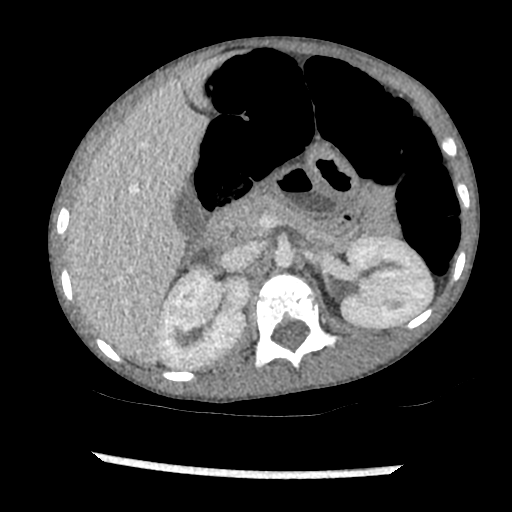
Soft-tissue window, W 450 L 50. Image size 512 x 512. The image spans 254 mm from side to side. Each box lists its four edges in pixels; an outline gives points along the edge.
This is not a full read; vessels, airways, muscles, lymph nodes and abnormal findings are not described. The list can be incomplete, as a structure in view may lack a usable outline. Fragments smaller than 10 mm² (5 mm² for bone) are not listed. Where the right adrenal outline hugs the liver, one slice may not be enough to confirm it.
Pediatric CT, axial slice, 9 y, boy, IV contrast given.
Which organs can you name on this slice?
Liver, right kidney, gallbladder, duodenum, large intestine, pancreas, stomach, spinal canal, small intestine and left kidney.
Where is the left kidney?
Outline (372, 235) (389, 236) (405, 243) (423, 261) (433, 283) (433, 298) (428, 306) (396, 327) (356, 327) (348, 323) (340, 311) (341, 301) (358, 291) (362, 277) (393, 264) (385, 262) (363, 271) (357, 271) (350, 265) (347, 252) (351, 244) (359, 237).
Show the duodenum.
Outline (199, 239) (206, 239) (221, 250) (218, 262) (223, 271) (219, 275) (214, 275) (204, 267) (187, 268) (184, 265) (184, 257) (187, 245) (191, 241).
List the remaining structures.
- Liver: outline (241, 48) (245, 49) (221, 59) (208, 73) (201, 88) (211, 108) (191, 169) (169, 207) (171, 219) (183, 241) (180, 267) (161, 299) (154, 321) (152, 347) (157, 362) (152, 367) (139, 365) (121, 355) (98, 333) (74, 293) (66, 254) (72, 209) (97, 152) (119, 123) (147, 95) (188, 68) (218, 54)
- Right kidney: outline (198, 268) (207, 271) (216, 281) (230, 274) (240, 274) (248, 280) (250, 295) (242, 308) (246, 326) (233, 349) (214, 366) (202, 370) (172, 371) (160, 363) (156, 354) (160, 311) (173, 284) (187, 272)
- Gallbladder: outline (183, 188) (186, 188) (189, 191) (195, 200) (199, 210) (201, 220) (201, 233) (199, 237) (194, 239) (188, 239) (184, 237) (172, 214) (173, 202) (178, 193)
- Large intestine: outline (262, 46) (342, 58) (415, 102) (437, 136) (462, 206) (462, 241) (446, 276) (432, 275) (424, 260) (402, 238) (394, 209) (394, 186) (361, 180) (339, 152) (320, 141) (276, 170) (243, 199) (204, 217) (188, 185) (200, 140) (212, 112) (212, 104) (203, 87) (211, 72) (224, 59)
- Pancreas: outline (255, 197) (265, 197) (276, 201) (320, 232) (330, 235) (350, 233) (351, 239) (347, 249) (340, 252) (318, 245) (272, 212) (263, 212) (257, 217) (260, 226) (272, 230) (268, 235) (249, 239) (224, 249) (208, 240) (205, 236) (205, 228) (213, 216) (225, 208)
- Stomach: outline (317, 144) (328, 146) (335, 151) (351, 168) (359, 183) (356, 193) (347, 205) (333, 216) (319, 217) (304, 214) (284, 201) (272, 189) (275, 177) (292, 164) (301, 162) (310, 148)
- Spinal canal: outline (288, 319) (298, 319) (303, 322) (306, 327) (306, 335) (304, 339) (295, 347) (284, 347) (275, 339) (274, 336) (274, 332) (278, 325)
- Small intestine: outline (362, 182) (370, 182) (379, 187) (392, 187) (392, 207) (400, 238) (378, 233) (359, 235) (353, 239) (350, 231) (328, 233) (311, 224) (312, 218) (333, 218) (342, 213) (357, 194)
- Bones: left=57, top=208, right=69, bottom=233; left=61, top=271, right=72, bottom=299; left=97, top=340, right=119, bottom=361; left=164, top=372, right=193, bottom=381; outline (283, 274) (294, 276) (307, 285) (311, 291) (312, 303) (317, 306) (319, 327) (335, 340) (330, 345) (305, 353) (297, 365) (283, 357) (257, 365) (256, 352) (260, 331) (256, 305) (260, 298) (260, 290) (271, 278) with a hole (283, 317) (301, 319) (310, 328) (309, 334) (294, 352) (270, 339) (273, 328); left=408, top=310, right=430, bottom=327; left=442, top=139, right=455, bottom=155; left=454, top=253, right=465, bottom=279; left=458, top=184, right=469, bottom=206
- Skin surface: outline (276, 38) (318, 40) (371, 56) (406, 73) (438, 100) (465, 146) (475, 177) (479, 223) (469, 277) (457, 302) (432, 333) (398, 360) (359, 379) (233, 403) (200, 403) (164, 397) (136, 385) (108, 367) (87, 347) (68, 321) (56, 295) (48, 254) (48, 226) (54, 199) (64, 172) (87, 131) (118, 97) (138, 81) (172, 60) (207, 46)